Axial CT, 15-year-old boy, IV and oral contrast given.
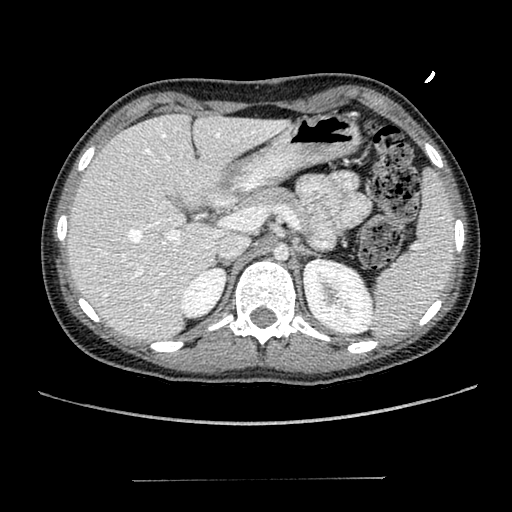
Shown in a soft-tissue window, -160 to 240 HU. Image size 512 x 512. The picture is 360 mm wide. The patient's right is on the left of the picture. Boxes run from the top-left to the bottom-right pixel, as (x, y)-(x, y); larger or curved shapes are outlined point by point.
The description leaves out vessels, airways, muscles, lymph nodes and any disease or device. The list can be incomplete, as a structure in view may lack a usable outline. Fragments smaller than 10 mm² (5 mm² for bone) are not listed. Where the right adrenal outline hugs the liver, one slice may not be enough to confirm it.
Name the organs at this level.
Liver, right kidney, duodenum, stomach, pancreas, vertebral canal, small bowel, left kidney, large bowel and spleen.
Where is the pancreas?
Outline (274, 187) (287, 188) (295, 195) (306, 216) (307, 228) (305, 231) (301, 226) (294, 210) (286, 202) (274, 204) (251, 204) (240, 209) (237, 208) (244, 200) (250, 196) (268, 188).
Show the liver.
Outline (167, 114) (182, 114) (194, 119) (215, 116) (290, 121) (233, 157) (226, 164) (221, 178) (196, 204) (187, 206) (181, 202) (178, 205) (188, 218) (221, 229) (223, 234) (211, 264) (188, 282) (181, 292) (183, 326) (180, 331) (166, 339) (150, 340) (112, 328) (87, 301) (69, 264) (67, 238) (80, 183) (98, 153) (123, 130).
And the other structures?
Right kidney: outline (216, 267) (223, 269) (226, 276) (223, 290) (218, 300) (214, 306) (202, 316) (195, 318) (185, 316) (182, 309) (182, 295) (185, 288) (198, 275) (206, 270)
Duodenum: outline (212, 190) (221, 194) (234, 196) (238, 199) (238, 201) (231, 207) (225, 209) (213, 209) (204, 203) (204, 199)
Stomach: outline (332, 112) (344, 114) (355, 121) (360, 135) (357, 149) (295, 171) (277, 183) (245, 195) (217, 189) (234, 161) (303, 116)
Vertebral canal: outline (259, 307) (271, 310) (275, 313) (277, 319) (266, 327) (257, 326) (251, 320) (250, 313) (251, 311)
Small bowel: outline (338, 169) (348, 170) (359, 178) (357, 191) (370, 200) (372, 207) (361, 222) (339, 237) (334, 247) (318, 251) (308, 243) (309, 215) (293, 183) (303, 174) (330, 173)
Left kidney: outline (320, 258) (350, 266) (361, 277) (372, 302) (372, 315) (365, 331) (338, 333) (320, 323) (313, 315) (305, 295) (303, 271) (309, 261)
Large bowel: outline (373, 118) (394, 124) (405, 133) (413, 149) (420, 177) (417, 213) (403, 232) (395, 258) (377, 271) (363, 267) (358, 258) (360, 230) (380, 209) (365, 186) (378, 159) (377, 150) (365, 134) (365, 125)
Spleen: outline (425, 168) (433, 169) (440, 176) (447, 192) (454, 230) (451, 269) (435, 300) (412, 326) (397, 335) (380, 338) (370, 329) (376, 309) (373, 287) (378, 277) (416, 240)
Bone: outline (62, 216) (65, 216) (67, 225) (65, 236) (61, 239) (57, 235) (57, 223); outline (89, 148) (93, 148) (93, 155) (89, 163) (81, 170) (78, 168) (79, 161); outline (81, 298) (85, 300) (93, 309) (99, 319) (97, 321) (93, 320) (81, 308) (79, 304) (79, 300); outline (158, 341) (180, 341) (182, 344) (175, 351) (164, 352) (157, 351) (151, 347) (153, 343); outline (263, 261) (277, 264) (288, 273) (295, 294) (293, 315) (300, 316) (310, 327) (328, 337) (328, 340) (311, 336) (298, 329) (286, 336) (273, 335) (261, 343) (255, 336) (234, 333) (229, 322) (215, 329) (208, 328) (226, 316) (231, 315) (233, 322) (237, 319) (235, 294) (240, 278) (248, 267) with a hole (264, 306) (276, 314) (277, 320) (266, 328) (259, 328) (250, 320) (249, 314); outline (360, 341) (374, 341) (376, 342) (376, 345) (368, 351) (352, 353) (348, 349) (348, 347) (353, 343); outline (437, 300) (439, 300) (441, 303) (439, 309) (428, 321) (423, 324) (420, 324) (419, 321) (427, 310); outline (426, 144) (429, 144) (439, 155) (442, 163) (440, 167) (431, 160) (425, 147); outline (457, 220) (461, 222) (464, 231) (463, 243) (459, 250) (456, 248) (454, 229)
Body surface (skin): outline (322, 72) (365, 76) (399, 92) (441, 137) (465, 177) (479, 224) (479, 264) (469, 303) (450, 335) (430, 352) (386, 371) (350, 381) (305, 387) (169, 381) (118, 369) (94, 359) (77, 347) (61, 327) (48, 300) (42, 275) (40, 242) (44, 213) (54, 182) (67, 156) (94, 121) (126, 93) (159, 80) (265, 80)